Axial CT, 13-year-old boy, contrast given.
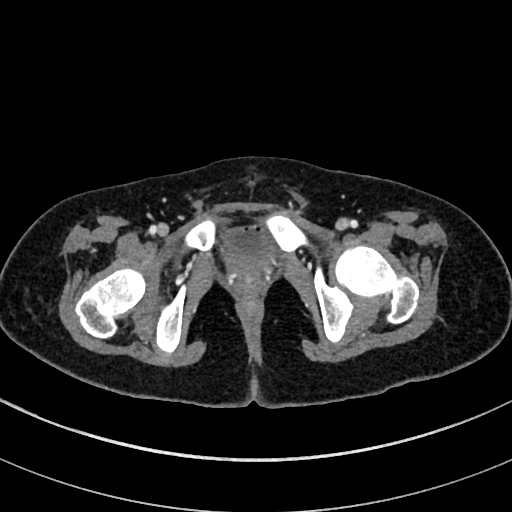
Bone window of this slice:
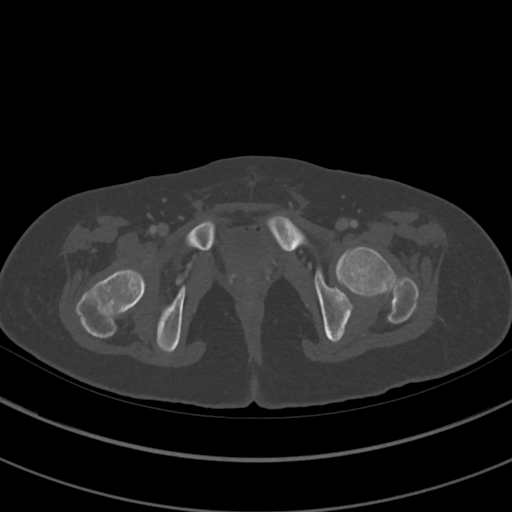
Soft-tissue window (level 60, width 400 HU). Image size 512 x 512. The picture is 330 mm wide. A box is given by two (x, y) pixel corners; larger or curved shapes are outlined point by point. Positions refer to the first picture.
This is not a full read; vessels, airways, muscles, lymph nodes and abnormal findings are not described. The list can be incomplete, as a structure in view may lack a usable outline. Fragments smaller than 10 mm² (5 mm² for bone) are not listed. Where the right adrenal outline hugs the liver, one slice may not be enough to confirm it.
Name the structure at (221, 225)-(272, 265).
Urinary bladder.
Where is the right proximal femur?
Outline (123, 269) (133, 270) (142, 277) (143, 292) (132, 306) (112, 317) (116, 329) (111, 335) (97, 337) (82, 325) (75, 308) (76, 305) (86, 291) (103, 279).
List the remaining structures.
- Prostate: (236, 271)-(262, 297)
- Rectum: (244, 300)-(256, 315)
- Left proximal femur: outline (356, 247) (374, 250) (392, 268) (398, 280) (408, 277) (415, 283) (418, 289) (417, 303) (405, 320) (394, 323) (388, 318) (392, 311) (393, 299) (393, 293) (390, 290) (371, 296) (360, 295) (338, 281) (336, 264) (339, 258) (344, 252)
- Other bones: outline (182, 286) (185, 287) (185, 295) (183, 300) (180, 338) (176, 347) (171, 352) (168, 352) (163, 350) (157, 344) (157, 325) (162, 311) (174, 300); (186, 220)-(214, 250); (267, 216)-(305, 251); outline (318, 269) (321, 271) (325, 284) (330, 288) (337, 287) (346, 295) (352, 305) (351, 313) (345, 325) (344, 332) (342, 336) (335, 342) (328, 339) (324, 331) (322, 312) (314, 284) (314, 277)
- Skin surface: outline (242, 156) (289, 158) (333, 170) (384, 178) (453, 204) (485, 232) (510, 266) (510, 331) (480, 360) (443, 377) (408, 383) (370, 397) (293, 408) (261, 405) (210, 408) (119, 395) (54, 369) (1, 332) (1, 264) (30, 226) (51, 207) (89, 190) (173, 174)